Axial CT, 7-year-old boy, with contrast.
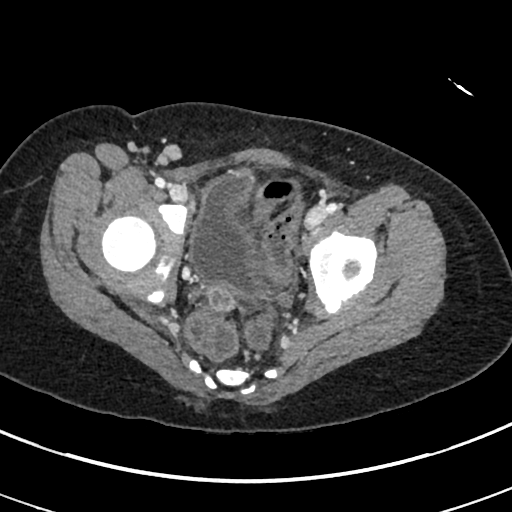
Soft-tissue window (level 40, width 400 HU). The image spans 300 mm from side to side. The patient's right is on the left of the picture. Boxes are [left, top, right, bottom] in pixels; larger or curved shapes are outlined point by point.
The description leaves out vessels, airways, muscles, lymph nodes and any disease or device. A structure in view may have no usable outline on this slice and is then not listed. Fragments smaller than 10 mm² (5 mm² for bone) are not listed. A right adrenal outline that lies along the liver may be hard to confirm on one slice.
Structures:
| Label | Position |
|---|---|
| Right proximal femur | outline 124,216 136,217 144,221 151,229 154,237 154,248 149,260 138,269 131,271 123,271 114,267 105,259 102,251 102,237 105,230 114,220 |
| Large intestine | outline 204,306 221,314 236,325 239,351 233,357 222,362 211,361 197,353 186,343 182,334 182,324 187,315 193,309; outline 273,176 290,176 298,182 303,193 304,210 295,281 277,298 273,339 266,351 258,352 247,348 243,340 245,319 263,304 258,254 255,240 240,220 239,213 253,212 258,186 |
| Urinary bladder | outline 232,171 248,171 255,176 249,205 246,209 239,209 236,218 253,242 260,291 258,302 199,277 188,264 190,237 201,190 211,177 |
| Other bones | [149, 291, 163, 301]; [156, 263, 169, 275]; outline 163,205 179,205 185,209 185,220 183,230 180,233 174,232 164,220 159,211 159,208; [190, 361, 199, 371]; [206, 378, 214, 387]; outline 221,370 244,372 246,374 246,377 239,383 225,383 217,375 218,372; [244, 387, 253, 392]; [267, 370, 275, 377]; outline 334,232 369,239 375,247 375,264 371,279 363,288 343,301 336,311 330,312 316,291 310,268 310,255 318,243 |
| Skin surface | outline 180,102 228,104 347,128 393,146 451,180 481,210 510,258 510,350 474,378 443,393 346,425 298,433 223,435 179,431 149,421 82,411 1,379 1,162 40,125 69,110 106,104 138,112 |